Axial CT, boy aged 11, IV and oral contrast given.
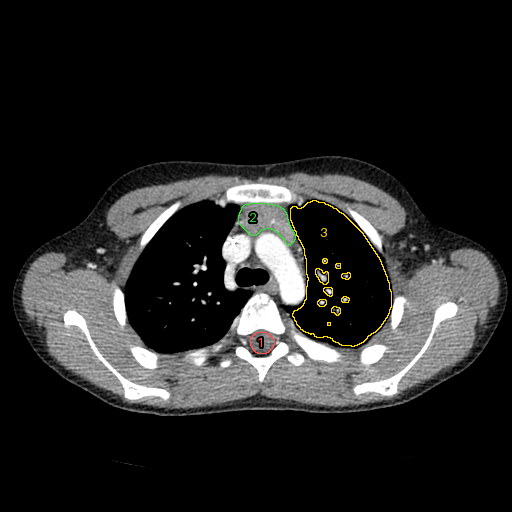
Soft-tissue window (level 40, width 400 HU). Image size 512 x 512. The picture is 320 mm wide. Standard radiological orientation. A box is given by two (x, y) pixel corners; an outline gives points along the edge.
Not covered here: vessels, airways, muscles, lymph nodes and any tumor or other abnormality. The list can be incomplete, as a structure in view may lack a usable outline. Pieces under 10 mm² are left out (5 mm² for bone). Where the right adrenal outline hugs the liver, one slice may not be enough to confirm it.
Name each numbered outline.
1: spinal canal
2: thymus
3: left lung
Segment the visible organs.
- Spinal canal: (250, 332)-(274, 353)
- Right lung: outline (200, 202) (211, 202) (222, 210) (229, 206) (236, 208) (235, 218) (219, 252) (225, 265) (221, 279) (228, 292) (233, 294) (246, 290) (250, 294) (217, 340) (174, 351) (159, 351) (150, 346) (130, 322) (126, 287) (137, 262) (161, 228) (181, 210) with a hole (205, 253) (208, 269) (198, 277) (192, 276) (189, 273) (191, 265) (198, 263) with a hole (201, 297) (210, 299) (207, 306) (199, 301)
- Left lung: outline (312, 200) (336, 208) (363, 233) (379, 257) (389, 282) (391, 307) (387, 317) (375, 332) (354, 346) (341, 345) (329, 337) (316, 337) (305, 332) (292, 316) (306, 298) (308, 278) (304, 249) (290, 220) (290, 208) (300, 208) with a hole (317, 268) (328, 273) (325, 284) (316, 275)
- Thymus: (238, 203)-(295, 245)
- Esophagus: (265, 280)-(277, 295)
- Skeleton: outline (69, 310) (77, 312) (84, 319) (89, 332) (89, 336) (95, 347) (101, 356) (121, 376) (130, 382) (141, 386) (165, 390) (169, 394) (168, 397) (165, 399) (159, 395) (146, 395) (137, 399) (130, 399) (126, 397) (122, 383) (117, 376) (95, 354) (85, 333) (76, 325) (70, 324) (67, 326) (65, 324) (64, 314); (113, 289)-(125, 325); (131, 347)-(156, 368); outline (175, 204) (178, 205) (175, 210) (162, 223) (153, 235) (145, 243) (142, 244) (142, 237) (151, 224) (161, 214); (194, 357)-(203, 364); (227, 184)-(291, 201); outline (280, 342) (283, 342) (287, 346) (287, 352) (272, 363) (262, 380) (260, 380) (259, 378) (259, 373) (257, 369) (247, 360) (241, 358) (236, 354) (236, 349) (242, 347) (245, 348) (253, 358) (266, 358) (272, 354) (272, 351); (237, 294)-(284, 334); (288, 354)-(303, 365); outline (295, 335) (298, 335) (317, 344) (325, 346) (335, 351) (338, 354) (338, 356) (334, 361) (330, 362) (325, 360) (314, 359) (297, 342) (294, 337); outline (350, 211) (353, 211) (360, 215) (372, 226) (380, 240) (380, 246) (378, 246) (371, 239) (355, 220); outline (448, 302) (452, 302) (456, 305) (457, 310) (455, 314) (450, 318) (442, 320) (436, 326) (426, 349) (399, 379) (395, 393) (384, 395) (379, 392) (365, 391) (357, 394) (354, 391) (355, 387) (358, 385) (388, 379) (399, 373) (407, 366) (418, 354) (429, 337) (432, 331) (436, 310) (441, 305); (361, 344)-(385, 364); (391, 297)-(405, 328)
- Outer skin contour: outline (316, 156) (354, 158) (380, 168) (408, 192) (431, 220) (476, 242) (496, 260) (509, 285) (509, 296) (488, 342) (463, 370) (409, 401) (366, 411) (314, 413) (256, 409) (159, 415) (129, 411) (106, 403) (57, 373) (27, 340) (13, 306) (14, 285) (23, 265) (45, 243) (80, 223) (103, 194) (130, 170) (165, 161) (268, 164)